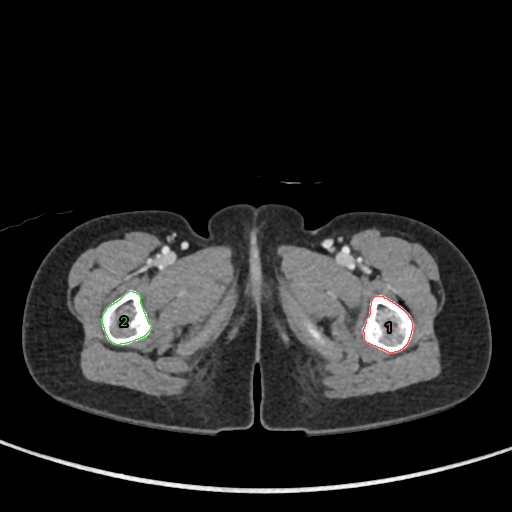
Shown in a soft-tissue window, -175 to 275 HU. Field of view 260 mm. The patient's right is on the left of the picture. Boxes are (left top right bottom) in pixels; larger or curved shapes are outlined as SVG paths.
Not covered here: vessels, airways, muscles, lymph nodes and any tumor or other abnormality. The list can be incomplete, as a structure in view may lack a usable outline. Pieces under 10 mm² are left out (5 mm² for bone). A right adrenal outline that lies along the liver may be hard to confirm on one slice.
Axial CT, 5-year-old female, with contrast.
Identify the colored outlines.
1: left proximal femur
2: right proximal femur
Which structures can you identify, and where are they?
- Right proximal femur: (102 291 151 344)
- Left proximal femur: (362 295 412 352)
- Skin surface: outline M237 204L284 205L312 224H321L352 212L396 214L422 222L445 236L473 269L487 307L491 354L487 371L477 389L459 405L419 419L362 431L308 435L262 427L218 434L154 429L70 407L40 388L23 354V314L36 271L64 235L93 218L141 210L171 212L201 226L218 211Z